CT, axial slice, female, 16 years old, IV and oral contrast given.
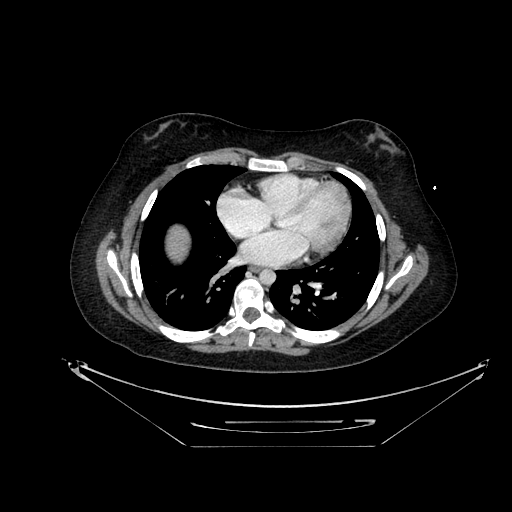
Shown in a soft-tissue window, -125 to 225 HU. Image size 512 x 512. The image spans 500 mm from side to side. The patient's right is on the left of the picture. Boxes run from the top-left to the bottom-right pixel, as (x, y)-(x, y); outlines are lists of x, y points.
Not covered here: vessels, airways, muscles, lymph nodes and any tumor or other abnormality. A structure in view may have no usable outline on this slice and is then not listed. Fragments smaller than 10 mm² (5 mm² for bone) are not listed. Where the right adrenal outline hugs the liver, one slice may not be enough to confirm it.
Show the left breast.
Outline (350, 120) (377, 123) (402, 141) (414, 163) (415, 179) (410, 185) (398, 190) (382, 189) (355, 167) (299, 151) (294, 145) (297, 132) (320, 130).
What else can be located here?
Right breast: outline (180, 113) (202, 114) (235, 124) (248, 130) (251, 140) (243, 145) (222, 146) (196, 153) (138, 177) (122, 175) (112, 170) (129, 136) (154, 120)
Right lung: outline (210, 165) (236, 166) (242, 171) (224, 185) (215, 201) (215, 215) (234, 244) (235, 251) (209, 278) (203, 293) (205, 302) (210, 302) (212, 290) (218, 292) (221, 289) (215, 286) (222, 277) (235, 270) (242, 277) (233, 288) (226, 313) (215, 324) (205, 329) (183, 329) (164, 320) (146, 295) (140, 271) (140, 240) (146, 219) (162, 189) (181, 172) with a hole (205, 199) (210, 201) (208, 206) (204, 201) with a hole (173, 221) (185, 223) (194, 237) (192, 254) (179, 268) (173, 268) (161, 250) (163, 232) with a hole (174, 287) (177, 289) (166, 300) (164, 294)
Liver: (164, 224)-(191, 263)
Heart: outline (256, 171) (317, 173) (339, 182) (347, 190) (351, 202) (349, 225) (339, 243) (323, 257) (302, 268) (271, 268) (244, 259) (221, 222) (216, 203) (229, 182)
Vertebral canal: (243, 307)-(260, 320)
Esophagus: (249, 266)-(260, 272)
Left lung: outline (339, 175) (348, 178) (363, 193) (373, 214) (379, 239) (377, 272) (365, 300) (346, 319) (320, 329) (317, 326) (301, 327) (274, 306) (272, 285) (278, 271) (301, 270) (316, 265) (334, 252) (346, 237) (352, 223) (352, 194) (337, 177) with a hole (323, 264) (326, 265) (324, 268) (315, 270) with a hole (301, 279) (304, 281) (300, 285) (300, 303) (289, 311) (291, 285) with a hole (309, 279) (323, 281) (323, 293) (337, 291) (338, 298) (330, 302) (315, 296) (305, 284) with a hole (308, 307) (318, 316) (312, 315) (307, 310)
Bone: outline (109, 251) (111, 251) (114, 254) (116, 258) (117, 269) (126, 281) (127, 288) (131, 295) (128, 295) (126, 293) (120, 278) (115, 270) (108, 263) (107, 256); (131, 254)-(142, 295); outline (155, 190) (156, 195) (153, 203) (147, 215) (142, 219) (142, 210) (150, 195); outline (162, 326) (188, 332) (206, 331) (209, 335) (201, 340) (180, 342) (171, 339) (163, 333) (160, 328); (188, 158)-(199, 167); outline (248, 279) (254, 279) (260, 285) (262, 289) (262, 302) (264, 304) (269, 302) (272, 306) (272, 309) (269, 311) (264, 305) (263, 311) (274, 320) (282, 321) (283, 325) (278, 332) (264, 326) (253, 329) (246, 329) (238, 326) (229, 333) (222, 335) (217, 331) (217, 329) (220, 326) (223, 327) (235, 316) (234, 313) (230, 313) (230, 309) (232, 308) (234, 311) (236, 309) (234, 305) (234, 298) (237, 294) (237, 288) (242, 282) with a hole (247, 308) (256, 308) (260, 312) (260, 316) (251, 323) (247, 322) (242, 315); (248, 332)-(255, 345); (249, 158)-(286, 171); (294, 329)-(337, 343); outline (337, 168) (342, 168) (356, 175) (363, 182) (365, 187) (362, 188) (359, 186) (348, 176) (339, 171); outline (380, 273) (383, 277) (382, 286) (375, 301) (370, 307) (368, 307) (368, 296) (374, 285) (376, 278); (376, 215)-(385, 239); outline (409, 256) (411, 257) (411, 267) (405, 274) (396, 278) (392, 284) (387, 288) (386, 286) (389, 281) (399, 272) (406, 258)
Body surface (skin): outline (179, 112) (208, 114) (262, 130) (314, 130) (353, 119) (370, 120) (391, 130) (411, 153) (423, 194) (451, 243) (457, 282) (448, 305) (399, 344) (372, 359) (347, 367) (305, 373) (246, 373) (178, 365) (137, 355) (100, 335) (82, 316) (72, 292) (70, 255) (76, 232) (92, 196) (125, 140) (147, 122)